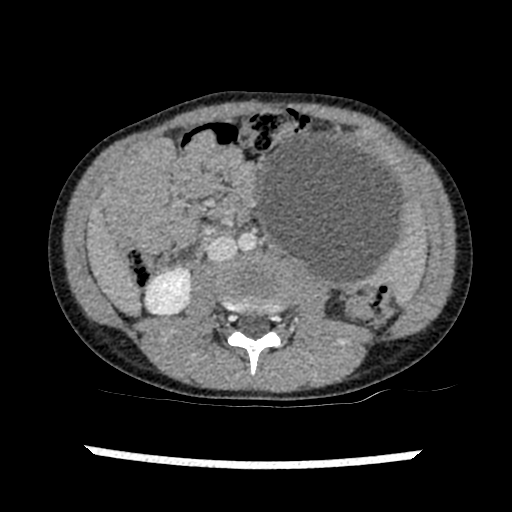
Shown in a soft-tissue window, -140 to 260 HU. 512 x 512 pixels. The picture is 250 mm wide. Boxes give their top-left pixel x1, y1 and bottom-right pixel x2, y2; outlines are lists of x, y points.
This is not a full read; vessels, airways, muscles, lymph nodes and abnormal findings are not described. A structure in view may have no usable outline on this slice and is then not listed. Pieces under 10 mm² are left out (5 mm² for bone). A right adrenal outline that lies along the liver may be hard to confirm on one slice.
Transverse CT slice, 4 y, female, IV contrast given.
Outlined structures:
The liver is at outline [95, 201, 100, 207, 139, 297, 141, 305, 139, 317, 130, 317, 121, 312, 105, 296, 93, 275, 86, 249, 86, 229, 90, 210]. The spleen is at outline [359, 128, 376, 132, 396, 151, 407, 166, 423, 202, 426, 264, 417, 290, 406, 305, 398, 301, 393, 285, 385, 280, 342, 287, 312, 278, 276, 251, 260, 229, 257, 179, 264, 159, 280, 144, 300, 134, 352, 132]. The duodenum is at outline [247, 222, 251, 222, 252, 224, 252, 227, 249, 230, 237, 235, 217, 236, 211, 240, 206, 246, 199, 263, 195, 267, 189, 268, 184, 266, 176, 266, 163, 271, 158, 270, 157, 261, 159, 257, 167, 250, 182, 249, 190, 245, 198, 237, 201, 227, 212, 223, 232, 227]. Small intestine: outline [214, 120, 232, 120, 237, 125, 237, 146, 248, 160, 256, 160, 259, 164, 253, 216, 242, 222, 227, 216, 203, 222, 190, 243, 167, 247, 154, 258, 136, 243, 121, 250, 99, 201, 106, 183, 127, 158, 156, 138, 165, 136, 176, 140, 187, 128]. The large intestine is at outline [132, 246, 139, 247, 150, 257, 156, 271, 156, 273, 147, 281, 141, 291, 138, 289, 123, 255, 124, 251]; x1=239 y1=106 x2=313 y2=153; x1=342 y1=282 x2=396 y2=328. The right kidney is at x1=143 y1=268 x2=190 y2=315. Skeleton: outline [236, 331, 253, 340, 257, 340, 269, 332, 274, 332, 280, 339, 280, 344, 278, 346, 268, 346, 259, 353, 256, 368, 253, 374, 250, 369, 250, 359, 247, 350, 243, 347, 233, 346, 228, 343, 228, 338]. Outer skin contour at outline [226, 91, 316, 93, 364, 102, 400, 124, 446, 168, 457, 186, 467, 214, 471, 235, 471, 276, 467, 295, 455, 321, 442, 339, 417, 362, 380, 383, 336, 397, 303, 401, 205, 399, 164, 391, 120, 371, 93, 352, 75, 332, 54, 292, 48, 262, 52, 214, 68, 177, 95, 145, 114, 132, 182, 102].